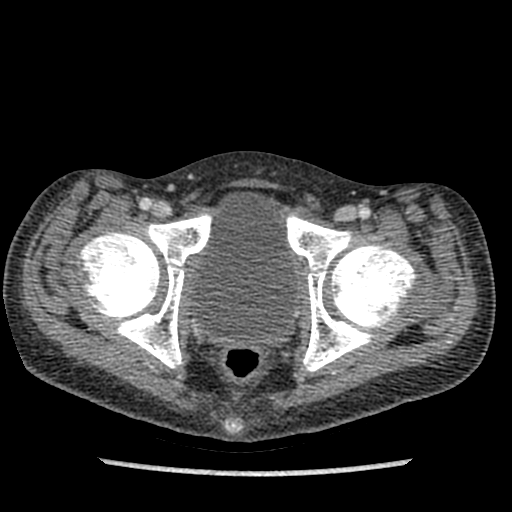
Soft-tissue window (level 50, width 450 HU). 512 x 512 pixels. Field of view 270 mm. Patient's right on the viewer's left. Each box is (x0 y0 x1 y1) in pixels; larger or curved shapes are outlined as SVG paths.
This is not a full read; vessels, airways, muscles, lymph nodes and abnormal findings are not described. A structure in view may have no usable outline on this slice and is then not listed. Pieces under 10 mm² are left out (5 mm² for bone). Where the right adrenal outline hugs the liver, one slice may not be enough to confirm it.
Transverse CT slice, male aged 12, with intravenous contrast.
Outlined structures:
The urinary bladder is at outline M246 192L261 194L278 204L285 237L300 279L298 307L291 328L283 337L267 344L209 339L195 328L188 310L192 274L210 238L216 209L229 196Z. Rectum: outline M227 346L253 347L260 351L263 356V362L258 374L249 384L243 387H237L233 385L226 378L220 366V353Z. Right femoral head at outline M107 234H126L137 238L150 248L157 261L158 280L153 297L145 307L131 315L111 316L103 313L89 301L82 286L78 255L87 243Z. The left femoral head is at outline M365 246L383 247L398 253L408 261L415 273L398 313L379 327L363 326L348 318L339 309L333 296L332 276L337 264L350 251Z. Other bones at outline M202 215H207L209 216L211 219L210 220V225L209 226L210 228L209 230V235L207 238V241L205 243V245L198 252L190 253L185 258L183 263L181 265H177L171 262L168 264L172 267L183 270V282L182 283V288L180 292V298L179 299L178 312L177 313V340L178 341V346L179 347L180 354L181 355V363L178 364L176 363L174 365V367H170L165 364L157 357L150 353L146 349L141 347L137 343L134 341H132L124 335H122L119 333L118 332V328L121 323L128 320H132L146 313H148L151 315H155L157 314L162 308V306L165 301L167 295L168 287L169 286V278L168 277L167 268L169 265L167 263L163 253L160 251L159 248L152 241L148 235L147 231L149 226L151 224L159 225L160 224H167L173 222H178L182 220H187L191 218L199 217Z; outline M292 216L349 234L347 245L331 259L324 270L322 304L333 320L345 322L370 335L367 343L347 351L314 371H310L303 361L312 332L308 275L322 272L324 268L313 270L308 259L291 247L287 237V219Z. Skin surface: outline M235 151L285 156L368 184L434 183L450 188L464 198L483 230L495 287L491 339L476 369L460 384L438 395L323 431L254 443L223 442L157 427L66 393L34 375L20 355L1 300V266L20 222L38 195L60 177L78 170L105 169L151 177L208 156Z.